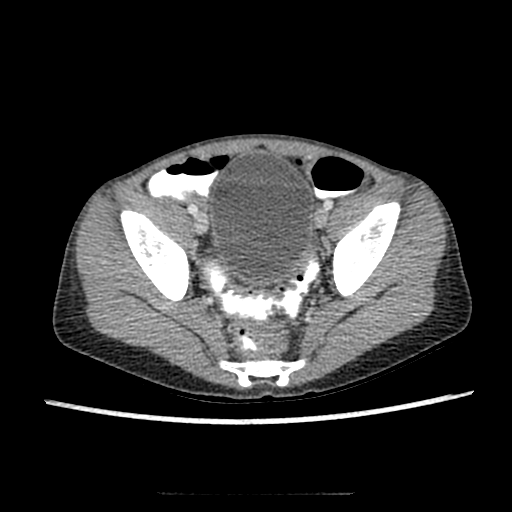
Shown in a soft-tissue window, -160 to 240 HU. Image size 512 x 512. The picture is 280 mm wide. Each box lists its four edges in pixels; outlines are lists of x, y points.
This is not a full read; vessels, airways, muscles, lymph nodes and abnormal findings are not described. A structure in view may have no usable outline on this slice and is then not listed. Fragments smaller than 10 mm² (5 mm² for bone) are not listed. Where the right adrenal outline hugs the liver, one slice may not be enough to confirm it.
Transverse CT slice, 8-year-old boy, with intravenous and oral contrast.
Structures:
Large bowel: outline (216, 155) (226, 156) (226, 159) (217, 172) (205, 199) (181, 201) (157, 197) (149, 192) (146, 184) (148, 178) (162, 168) (187, 158); outline (206, 252) (213, 254) (233, 279) (249, 287) (267, 288) (281, 284) (292, 276) (310, 254) (317, 256) (322, 275) (294, 318) (235, 319) (220, 311) (197, 271) (198, 258); outline (311, 155) (336, 155) (352, 160) (363, 169) (367, 176) (367, 181) (360, 188) (345, 195) (318, 197) (314, 192) (307, 174) (298, 161) (299, 158). The bladder is at outline (257, 149) (284, 158) (305, 181) (312, 197) (310, 236) (303, 255) (281, 279) (264, 284) (240, 279) (228, 269) (216, 249) (210, 217) (210, 197) (221, 171) (239, 155). Rectum at outline (231, 323) (280, 324) (284, 326) (288, 332) (288, 350) (284, 354) (268, 357) (243, 357) (237, 355) (234, 353) (234, 349) (226, 332) (227, 327). Bone: outline (126, 210) (144, 215) (184, 251) (188, 264) (188, 285) (181, 299) (172, 300) (166, 297) (141, 268) (125, 236) (121, 215); outline (265, 360) (276, 360) (282, 362) (296, 362) (299, 360) (303, 360) (304, 364) (288, 375) (288, 381) (283, 386) (277, 384) (277, 381) (279, 379) (278, 374) (266, 377) (249, 375) (247, 378) (251, 383) (248, 386) (242, 386) (238, 382) (238, 376) (236, 373) (224, 369) (220, 366) (220, 362) (222, 361) (240, 364) (248, 361) (257, 362); outline (390, 202) (398, 205) (399, 212) (394, 232) (382, 258) (367, 279) (352, 294) (343, 295) (338, 290) (333, 275) (333, 257) (336, 246) (377, 205). Body surface (skin): outline (247, 133) (309, 138) (347, 154) (407, 172) (426, 183) (446, 208) (457, 238) (471, 298) (471, 312) (465, 327) (442, 343) (371, 377) (294, 399) (241, 401) (184, 393) (146, 381) (67, 347) (54, 329) (54, 299) (70, 231) (91, 194) (112, 178) (160, 156) (203, 140).